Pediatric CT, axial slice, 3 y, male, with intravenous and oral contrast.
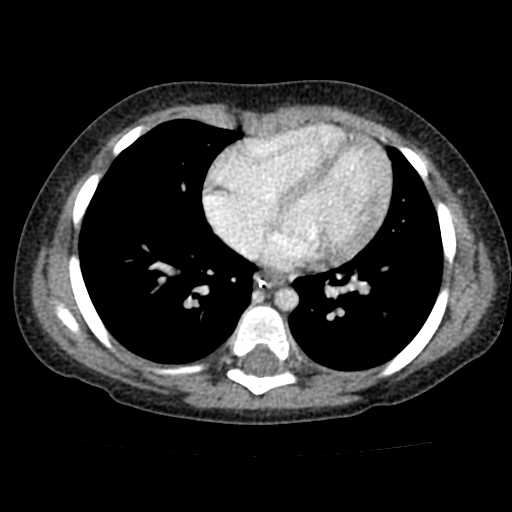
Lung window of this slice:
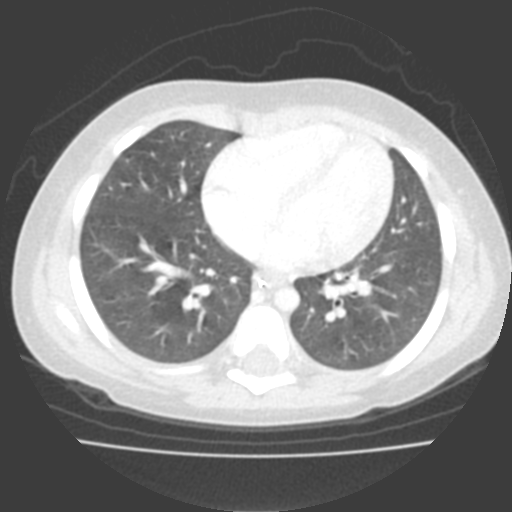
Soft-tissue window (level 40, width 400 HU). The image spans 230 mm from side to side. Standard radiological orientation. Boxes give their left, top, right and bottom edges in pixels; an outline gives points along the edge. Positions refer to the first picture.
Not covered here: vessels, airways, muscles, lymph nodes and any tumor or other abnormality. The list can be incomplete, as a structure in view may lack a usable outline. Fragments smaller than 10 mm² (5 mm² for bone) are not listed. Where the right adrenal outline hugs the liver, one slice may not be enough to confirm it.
On this slice:
[{"structure": "vertebral canal", "location": ["outline (255, 348) (269, 349) (275, 357) (274, 368) (265, 375) (258, 375) (253, 373) (246, 365) (247, 356)"]},
{"structure": "right lung", "location": ["outline (175, 120) (197, 122) (236, 134) (235, 139) (211, 160) (201, 184) (200, 202) (212, 234) (224, 247) (248, 263) (252, 271) (249, 301) (231, 332) (201, 357) (183, 362) (164, 362) (133, 351) (105, 324) (84, 279) (80, 235) (92, 199) (115, 160) (154, 128) with a hole (154, 256) (184, 273) (158, 287) (155, 281) (158, 273) (147, 268) with a hole (201, 283) (211, 286) (210, 293) (201, 300) (199, 308) (185, 310) (181, 304) (183, 298) (192, 286)"], "area": "area 56.3 cm²"},
{"structure": "left lung", "location": ["outline (394, 157) (402, 158) (412, 168) (435, 215) (441, 256) (437, 290) (423, 322) (390, 357) (360, 368) (343, 369) (327, 365) (312, 357) (292, 331) (290, 320) (301, 302) (296, 282) (310, 277) (321, 280) (318, 291) (330, 304) (324, 314) (328, 323) (346, 315) (346, 298) (368, 298) (379, 288) (374, 274) (362, 275) (360, 269) (367, 257) (366, 249) (390, 212) (394, 195) with a hole (385, 263) (392, 267) (378, 274) (375, 270)"], "area": "area 29.9 cm²"},
{"structure": "heart", "location": ["outline (315, 122) (345, 126) (376, 141) (390, 163) (390, 197) (377, 229) (349, 258) (317, 271) (281, 274) (250, 260) (217, 234) (206, 217) (202, 200) (205, 180) (215, 158) (237, 140) (248, 136) (262, 137)"], "area": "area 45.0 cm²"},
{"structure": "esophagus", "location": ["left=254, top=272, right=275, bottom=292"]},
{"structure": "bone", "location": ["left=58, top=307, right=77, bottom=331", "outline (72, 258) (76, 259) (78, 263) (83, 284) (89, 299) (105, 330) (106, 337) (109, 343) (108, 346) (93, 332) (78, 307) (74, 297) (69, 274) (69, 265)", "outline (94, 175) (97, 176) (97, 183) (95, 189) (83, 213) (75, 222) (73, 217) (73, 209) (77, 195) (86, 181)", "left=114, top=127, right=141, bottom=153", "left=163, top=364, right=206, bottom=373", "outline (230, 370) (239, 370) (245, 375) (252, 375) (256, 377) (273, 377) (288, 373) (294, 378) (294, 380) (290, 383) (275, 386) (262, 393) (256, 394) (243, 384) (230, 378) (227, 374)", "outline (256, 307) (263, 309) (270, 308) (275, 311) (281, 319) (285, 338) (288, 343) (287, 356) (284, 359) (281, 360) (266, 343) (261, 342) (256, 343) (243, 355) (238, 355) (234, 352) (234, 342) (237, 339) (242, 320) (247, 312)", "outline (444, 291) (447, 294) (447, 299) (443, 314) (436, 329) (426, 344) (405, 365) (390, 373) (384, 373) (394, 359) (420, 331) (428, 319) (439, 296)", "left=401, top=148, right=426, bottom=176", "outline (440, 204) (444, 205) (449, 211) (455, 234) (455, 251) (451, 260) (446, 255) (442, 242) (438, 215) (438, 206)"]},
{"structure": "body surface (skin)", "location": ["outline (308, 79) (350, 82) (393, 98) (437, 129) (472, 169) (510, 239) (510, 302) (491, 345) (435, 386) (405, 401) (336, 419) (273, 425) (214, 423) (144, 411) (121, 403) (95, 387) (61, 375) (39, 360) (26, 343) (14, 310) (16, 253) (34, 200) (56, 163) (80, 133) (120, 100) (159, 84) (178, 81) (265, 83)"]}]